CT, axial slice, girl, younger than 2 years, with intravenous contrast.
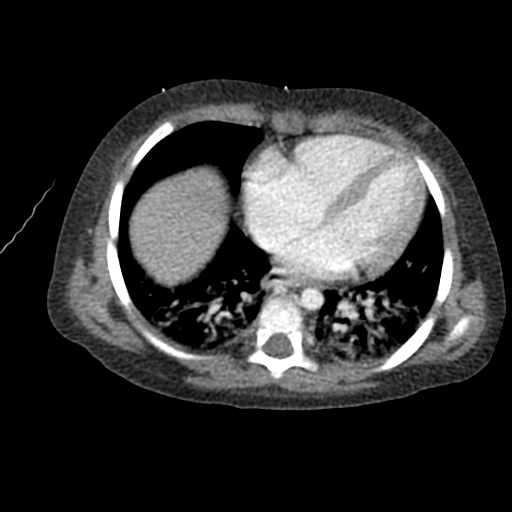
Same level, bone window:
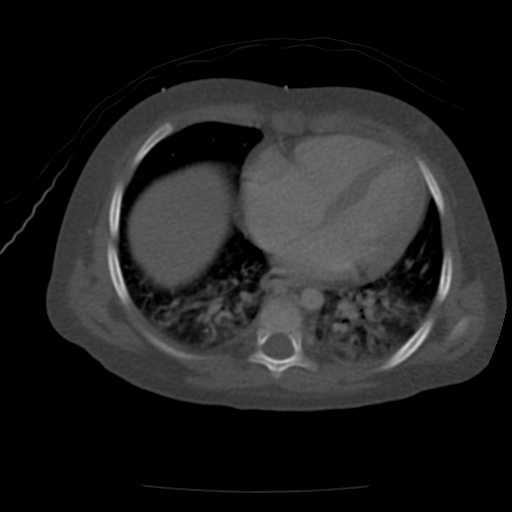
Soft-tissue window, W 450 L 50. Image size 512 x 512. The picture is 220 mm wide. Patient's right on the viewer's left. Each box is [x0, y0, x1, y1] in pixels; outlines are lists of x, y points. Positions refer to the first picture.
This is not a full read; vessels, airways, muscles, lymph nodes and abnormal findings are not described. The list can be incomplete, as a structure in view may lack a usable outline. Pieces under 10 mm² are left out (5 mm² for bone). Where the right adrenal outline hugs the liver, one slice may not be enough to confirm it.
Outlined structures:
[{"structure": "right lung", "location": ["outline 206,120 253,126 263,132 262,140 242,166 236,191 232,193 220,172 210,165 193,166 157,181 141,195 129,216 128,236 132,254 155,283 172,289 190,281 206,266 232,222 268,257 270,267 259,281 257,295 260,303 255,317 248,321 244,316 243,308 252,297 246,291 240,294 232,308 224,305 218,297 210,302 202,316 213,330 214,343 191,346 173,339 159,323 148,319 136,307 122,274 118,243 122,198 139,163 165,137 186,125", "[216, 327, 225, 336]"], "area": "27.1 cm²"},
{"structure": "liver", "location": ["outline 198,167 212,169 225,186 230,206 229,219 216,247 195,272 182,280 165,282 154,276 138,258 130,238 130,222 140,200 153,186"], "area": "15.6 cm²"},
{"structure": "heart", "location": ["outline 322,134 352,136 399,150 415,161 423,178 426,204 417,229 396,260 366,281 345,283 315,277 261,246 250,235 244,221 240,177 253,148 272,139"], "area": "40.8 cm²"},
{"structure": "esophagus", "location": ["[261, 268, 303, 287]"], "area": "1.2 cm²"},
{"structure": "spinal canal", "location": ["[267, 333, 292, 357]"]},
{"structure": "left lung", "location": ["outline 429,197 437,207 443,236 441,271 433,303 404,342 378,355 361,353 354,344 354,329 357,326 370,328 381,314 375,299 369,294 362,295 357,288 381,275 400,256 416,230"], "area": "12.8 cm²"},
{"structure": "left nipple region", "location": ["[409, 115, 440, 138]"]},
{"structure": "bones", "location": ["outline 109,241 115,249 121,276 129,299 126,306 118,296 109,275 107,264 107,247", "[108, 182, 122, 238]", "outline 166,123 168,123 172,127 172,129 158,140 134,165 132,165 135,155 145,141 157,129", "outline 147,334 149,334 174,350 193,357 187,358 174,355 156,345 148,337", "outline 274,300 277,300 283,305 291,303 296,309 300,318 298,330 301,333 301,353 303,358 315,367 314,369 300,365 292,365 285,369 280,376 275,377 264,364 250,360 250,357 259,349 257,345 257,332 263,327 261,315 with a hole 275,331 282,331 288,335 294,348 293,354 289,357 283,359 272,358 259,349", "outline 430,318 432,319 430,330 421,344 401,362 392,367 382,369 381,367", "outline 417,158 425,164 437,182 444,203 443,214 441,213 424,179 418,162 416,160", "[437, 251, 452, 301]", "[452, 318, 467, 335]"]},
{"structure": "skin surface", "location": ["outline 206,79 238,79 296,88 368,90 408,104 445,134 462,158 478,191 507,291 507,306 497,338 489,357 477,372 461,381 398,399 354,407 315,410 239,408 185,401 140,387 108,369 56,328 47,305 52,265 68,202 90,156 108,131 142,101 173,86"]}]